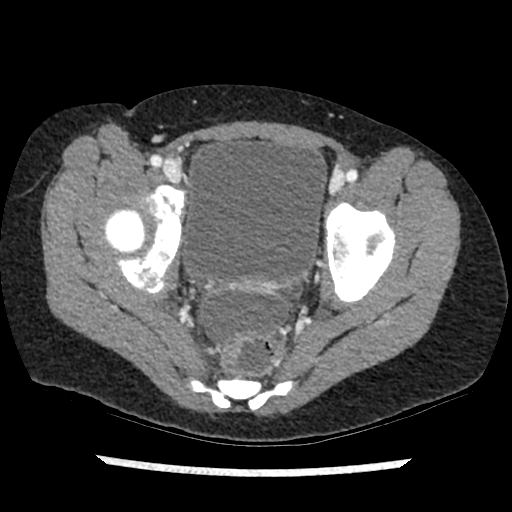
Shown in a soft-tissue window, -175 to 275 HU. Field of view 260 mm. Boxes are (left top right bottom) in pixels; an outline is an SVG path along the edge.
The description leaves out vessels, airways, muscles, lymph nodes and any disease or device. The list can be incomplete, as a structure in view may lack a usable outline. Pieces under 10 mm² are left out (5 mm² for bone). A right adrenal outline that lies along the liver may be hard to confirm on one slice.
Axial CT image, 10 y, female, contrast-enhanced.
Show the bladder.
Outline M226 141L300 145L321 155L326 174L315 250L308 272L300 279L287 283L262 280L201 282L187 272L184 244L191 201L192 160L202 147Z.
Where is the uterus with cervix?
At (226 281 279 293).
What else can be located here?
Head of the right femur: (104 208 145 253)
Rectum: (221 334 281 376)
Remaining bones: outline M161 185H168L183 192L184 201L179 215L180 240L175 255L160 278L163 286L156 292H150L146 289L152 288L156 284L154 276H150L143 287H136L128 281L118 262L137 258L142 261L152 247L158 223L162 221L156 218L150 210L151 207L155 210L154 201L152 199L147 201L146 199Z; outline M234 379L258 382L260 387L255 394L246 398H234L225 394L223 396L230 404L226 408L219 407L215 404L212 400L211 394L208 391H195L192 388L191 384V382L195 380L201 383L204 387L219 392L221 390L218 386L219 381Z; outline M288 381L291 382V387L284 395H271L263 404L253 410L249 406L248 402L258 394L271 391L279 383Z; outline M341 203H347L359 211L377 210L382 213L395 241L391 260L373 287L360 299L349 302L340 299L334 290L327 257V217Z
Body surface (skin): outline M208 84L279 87L330 100L408 134L458 170L489 219L510 285L509 301L489 358L469 386L445 398L350 431L276 443H245L202 437L150 423L87 397L44 385L32 376L1 300L0 271L1 211L30 137L49 116L69 106L99 102L132 104L169 90Z